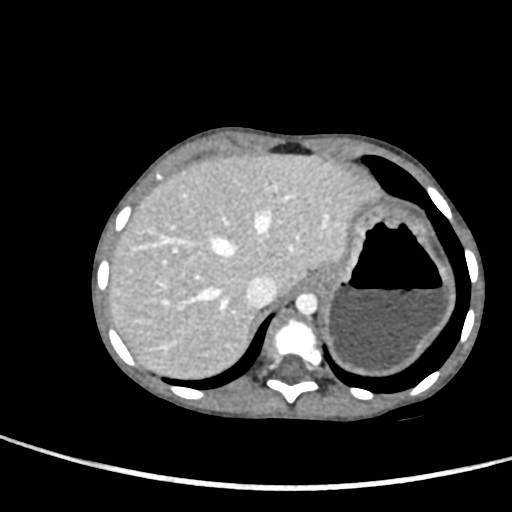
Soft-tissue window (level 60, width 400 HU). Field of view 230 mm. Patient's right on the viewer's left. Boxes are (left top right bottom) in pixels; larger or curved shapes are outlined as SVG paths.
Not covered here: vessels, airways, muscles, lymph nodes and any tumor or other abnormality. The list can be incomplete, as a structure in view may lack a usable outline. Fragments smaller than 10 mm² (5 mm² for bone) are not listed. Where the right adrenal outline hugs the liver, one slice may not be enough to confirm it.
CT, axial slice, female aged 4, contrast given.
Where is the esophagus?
Outline M321 269H328L334 274V282L332 286L327 291L322 293L315 292L309 289L307 286L309 278Z.
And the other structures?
- Vertebral canal: outline M288 354H295L301 358L309 372V375L306 379L296 383H287L276 377V367L281 360Z
- Right lung: outline M263 324H266V327L263 332L261 346L257 354L249 364V366L242 373L214 387H196L187 384L215 378L233 368L244 357Z
- Left lung: outline M367 156H376L394 164L424 190L451 227L463 251L469 277V302L453 348L436 369L414 385L395 391H373L350 385L337 375L335 369L360 378H389L405 372L426 353L450 323L456 309L458 288L452 262L426 209L411 199L385 189L364 160Z
- Liver: outline M242 154H289L329 160L372 181L379 190V197L362 206L353 216L340 261L334 266L312 269L297 285L266 306L256 317L244 348L231 364L200 377L171 376L152 371L130 353L112 317L110 272L120 236L140 203L164 180L200 160Z
- Stomach: outline M381 202L397 204L417 224L452 281L454 303L441 328L411 362L392 373L370 376L349 370L333 358L325 339V312L328 298L348 259L356 221Z
- Bone: (97 261 108 289); (109 330 133 365); (115 207 130 230); (172 387 202 399); outline M269 380H277L289 386L301 382L312 381L317 387L313 390L302 391L297 395L293 401L289 402L280 391L270 387L267 384Z; outline M290 320L300 322L311 330L315 340L313 347L319 352L320 356L319 362L316 365L304 359L297 353L289 352L280 354L278 352L275 344V336L284 326L289 323Z; (351 388 372 399); (411 372 438 395); (428 187 451 218); (461 310 474 341); (465 250 477 281)
- Body surface (skin): outline M221 127H246L289 134H356L397 149L430 176L467 231L481 276L480 314L473 340L457 369L437 390L423 399L355 423L322 424L289 419L242 421L210 417L168 401L136 383L116 364L101 339L92 306V265L104 226L124 194L159 156L193 135Z